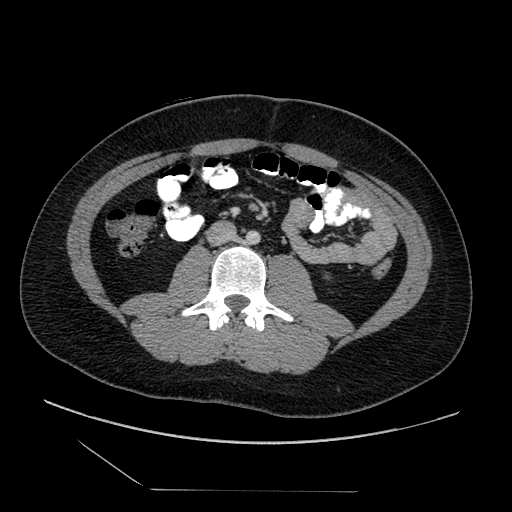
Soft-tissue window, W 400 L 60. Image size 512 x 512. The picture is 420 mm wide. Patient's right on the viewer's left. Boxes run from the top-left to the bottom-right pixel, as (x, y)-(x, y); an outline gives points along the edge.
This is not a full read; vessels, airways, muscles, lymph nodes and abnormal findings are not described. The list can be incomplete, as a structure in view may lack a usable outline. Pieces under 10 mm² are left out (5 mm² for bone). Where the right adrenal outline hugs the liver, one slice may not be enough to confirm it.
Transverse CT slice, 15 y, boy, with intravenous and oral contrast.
Structures:
| Organ or tissue | Where |
|---|---|
| Small intestine | outline (212, 155) (228, 156) (231, 165) (239, 174) (239, 182) (229, 189) (216, 190) (196, 175) (192, 187) (180, 198) (191, 206) (194, 214) (200, 212) (206, 219) (193, 238) (187, 242) (177, 241) (165, 228) (164, 203) (156, 191) (156, 177) (160, 171) (180, 160); outline (262, 149) (275, 150) (306, 164) (332, 170) (361, 186) (377, 200) (398, 229) (399, 238) (394, 249) (370, 266) (354, 263) (315, 265) (299, 257) (292, 249) (281, 221) (290, 200) (311, 189) (288, 177) (274, 177) (252, 169) (252, 155); 89.9 cm² |
| Large intestine | outline (144, 196) (152, 196) (161, 204) (160, 218) (153, 233) (144, 242) (142, 251) (133, 258) (124, 258) (118, 253) (118, 242) (106, 234) (104, 216) (113, 207) (123, 207) (131, 210) (134, 202); outline (388, 256) (391, 256) (393, 258) (390, 269) (383, 278) (377, 281) (373, 281) (371, 279) (372, 269); 18.3 cm² |
| Bones | outline (234, 247) (247, 248) (260, 258) (265, 270) (263, 288) (265, 298) (288, 314) (292, 318) (291, 321) (266, 313) (263, 316) (263, 329) (249, 326) (245, 322) (247, 314) (242, 310) (250, 300) (240, 293) (230, 294) (224, 298) (224, 303) (230, 310) (225, 313) (228, 319) (214, 330) (210, 328) (206, 313) (182, 314) (184, 310) (200, 302) (208, 294) (216, 259) (225, 250) |
| Skin surface | outline (224, 94) (294, 98) (346, 110) (398, 138) (433, 175) (463, 237) (472, 293) (471, 314) (463, 343) (454, 359) (433, 379) (396, 399) (360, 413) (332, 419) (291, 419) (221, 403) (198, 403) (179, 398) (153, 399) (111, 387) (57, 359) (34, 339) (22, 313) (20, 271) (36, 219) (60, 179) (94, 145) (127, 122) (169, 102) |